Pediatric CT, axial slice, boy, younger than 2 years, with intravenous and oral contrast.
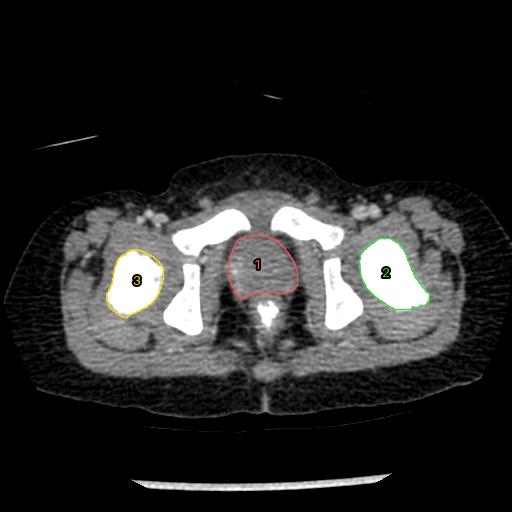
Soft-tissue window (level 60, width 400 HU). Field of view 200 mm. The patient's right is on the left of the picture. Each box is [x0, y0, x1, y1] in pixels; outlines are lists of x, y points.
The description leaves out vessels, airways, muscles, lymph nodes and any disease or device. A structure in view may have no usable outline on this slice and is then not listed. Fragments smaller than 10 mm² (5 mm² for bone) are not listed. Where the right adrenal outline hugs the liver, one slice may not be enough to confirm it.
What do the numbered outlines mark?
1: prostate gland
2: upper left femur
3: head of the right femur
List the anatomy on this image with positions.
| Structure | Location |
|---|---|
| Head of the right femur | outline 132,249 141,250 159,261 163,268 163,279 157,296 150,304 127,317 123,317 110,308 106,300 106,293 112,283 117,259 |
| Prostate gland | outline 254,235 273,238 288,252 297,270 297,285 293,290 286,293 256,292 243,297 235,292 228,278 230,254 238,239 |
| Rectum | [250, 293, 285, 344] |
| Upper left femur | outline 378,238 391,238 403,247 415,277 429,293 429,301 425,305 413,309 394,309 379,300 366,288 360,275 360,254 |
| Remaining bones | [163, 263, 202, 335]; outline 227,209 234,209 241,212 249,222 249,229 240,229 219,243 204,245 196,256 185,254 175,245 172,237 176,233 202,224; outline 285,206 301,210 310,217 324,224 340,228 343,231 341,241 330,249 324,249 314,238 299,240 279,229 273,230 271,228 272,219 274,215; [324, 257, 363, 329] |
| Body surface (skin) | outline 252,153 309,156 325,163 344,180 363,186 391,180 450,182 470,190 483,200 510,239 511,270 499,332 479,378 466,385 404,403 326,409 298,415 263,412 204,418 159,415 136,407 79,401 40,390 16,343 5,294 26,245 41,223 58,208 86,196 113,190 158,194 167,187 174,174 186,166 221,156 |